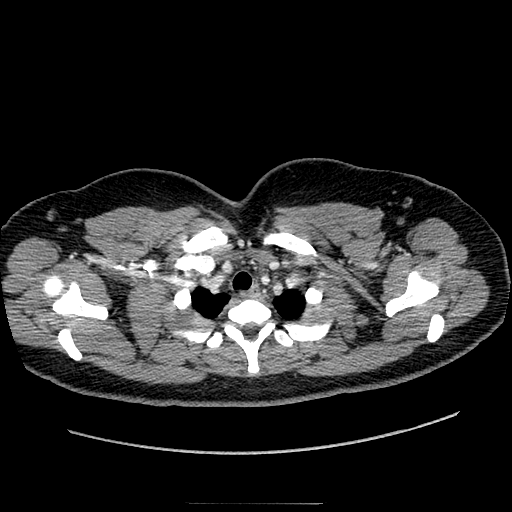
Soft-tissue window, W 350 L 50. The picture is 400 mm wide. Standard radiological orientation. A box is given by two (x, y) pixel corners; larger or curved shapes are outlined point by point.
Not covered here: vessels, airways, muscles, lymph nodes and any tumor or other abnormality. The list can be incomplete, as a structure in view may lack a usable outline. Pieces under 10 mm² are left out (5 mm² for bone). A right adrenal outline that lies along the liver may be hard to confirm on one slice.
Transverse CT slice, 16 y, female, with intravenous and oral contrast.
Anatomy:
[{"structure": "right lung", "location": ["(192, 288)-(228, 317)"]},
{"structure": "spinal canal", "location": ["(241, 323)-(259, 336)"]},
{"structure": "esophagus", "location": ["(241, 288)-(260, 297)"]},
{"structure": "left lung", "location": ["(274, 290)-(303, 318)"]},
{"structure": "bones", "location": ["(45, 279)-(61, 294)", "outline (72, 282) (75, 282) (78, 285) (80, 295) (84, 301) (92, 305) (103, 306) (106, 309) (107, 316) (104, 319) (94, 318) (91, 316) (82, 316) (77, 314) (60, 314) (53, 309) (53, 305) (69, 290)", "outline (63, 329) (67, 329) (70, 331) (70, 335) (74, 345) (81, 354) (81, 357) (77, 360) (69, 355) (58, 340) (57, 337) (60, 331)", "(173, 288)-(190, 308)", "(186, 226)-(227, 252)", "(188, 332)-(209, 342)", "(207, 332)-(221, 348)", "outline (268, 322) (271, 322) (274, 326) (269, 334) (260, 343) (257, 349) (257, 361) (259, 369) (256, 372) (249, 372) (248, 360) (245, 352) (241, 346) (225, 332) (224, 328) (227, 324) (232, 325) (241, 332) (245, 340) (253, 342) (257, 339) (260, 330)", "(228, 300)-(270, 324)", "outline (283, 232) (290, 233) (296, 237) (305, 240) (313, 248) (315, 255) (312, 253) (299, 254) (275, 243) (264, 243) (265, 238) (270, 235) (279, 234)", "(275, 324)-(327, 346)", "(305, 288)-(321, 303)", "outline (413, 271) (416, 272) (423, 280) (435, 285) (438, 289) (437, 294) (420, 304) (405, 307) (389, 316) (386, 313) (387, 303) (390, 300) (399, 297) (406, 291) (408, 276)", "(427, 314)-(444, 341)"]},
{"structure": "skin surface", "location": ["outline (314, 157) (419, 176) (451, 190) (475, 209) (498, 235) (510, 265) (510, 292) (497, 328) (462, 356) (414, 379) (378, 389) (264, 407) (152, 406) (105, 399) (61, 387) (34, 374) (26, 366) (1, 292) (1, 228) (17, 210) (43, 196) (73, 190) (108, 174) (132, 168) (178, 172) (228, 198) (237, 199) (272, 168) (290, 160)"]}]